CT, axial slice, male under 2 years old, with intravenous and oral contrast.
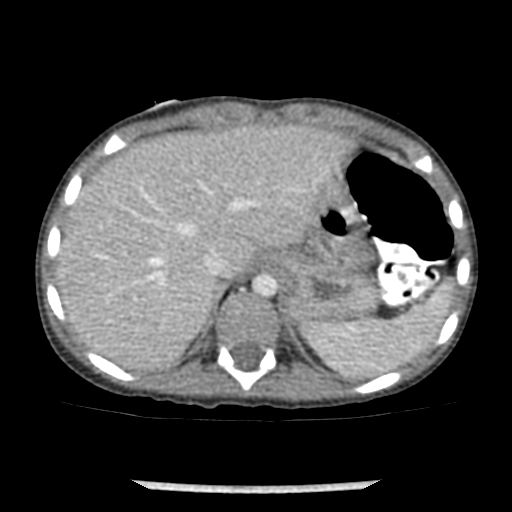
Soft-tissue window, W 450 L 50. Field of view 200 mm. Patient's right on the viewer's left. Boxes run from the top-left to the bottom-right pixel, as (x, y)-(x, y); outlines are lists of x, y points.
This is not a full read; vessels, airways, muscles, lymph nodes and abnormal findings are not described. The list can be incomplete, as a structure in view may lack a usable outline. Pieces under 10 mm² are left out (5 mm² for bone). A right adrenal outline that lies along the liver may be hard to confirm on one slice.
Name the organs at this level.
Liver, spinal canal, esophagus, stomach, spleen and large intestine.
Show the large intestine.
Outline (364, 147) (391, 152) (428, 177) (443, 198) (455, 232) (454, 252) (441, 267) (438, 281) (421, 297) (395, 307) (386, 306) (382, 300) (376, 275) (378, 255) (368, 228) (342, 180) (344, 161).
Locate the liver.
Outline (256, 125) (316, 128) (339, 134) (357, 144) (343, 157) (333, 181) (319, 194) (303, 238) (280, 245) (257, 245) (243, 263) (217, 253) (206, 254) (202, 259) (203, 267) (215, 279) (211, 306) (203, 325) (171, 366) (136, 369) (93, 350) (72, 327) (57, 283) (57, 262) (66, 219) (84, 185) (109, 160) (150, 138).
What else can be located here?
Spinal canal: (233, 342)-(261, 366)
Esophagus: (262, 249)-(291, 265)
Stomach: outline (331, 186) (346, 194) (363, 224) (368, 255) (360, 270) (375, 285) (378, 304) (372, 312) (359, 316) (297, 319) (290, 312) (290, 299) (297, 286) (293, 265) (295, 262) (319, 263) (324, 259) (314, 238) (314, 217) (321, 194)
Spleen: outline (447, 276) (454, 279) (454, 284) (440, 329) (418, 353) (383, 373) (362, 379) (339, 374) (326, 364) (298, 329) (302, 321) (395, 318) (413, 306) (423, 304)
Skeleton: (47, 227)-(60, 256); (47, 285)-(64, 319); (64, 175)-(81, 204); (88, 353)-(132, 380); (104, 135)-(125, 154); outline (222, 347) (224, 347) (227, 350) (233, 360) (233, 367) (242, 372) (258, 371) (260, 369) (260, 362) (268, 349) (270, 349) (273, 352) (275, 364) (273, 367) (268, 369) (261, 375) (248, 389) (244, 389) (239, 381) (222, 365) (219, 364) (218, 359); (356, 373)-(399, 393); (415, 156)-(431, 172); (437, 313)-(457, 343); (448, 200)-(462, 227); (457, 258)-(469, 284)
Outer skin contour: outline (215, 95) (264, 99) (318, 97) (351, 103) (403, 124) (425, 140) (444, 162) (462, 193) (471, 219) (477, 250) (477, 282) (459, 339) (446, 358) (422, 380) (381, 399) (330, 409) (197, 408) (106, 391) (78, 375) (53, 349) (38, 310) (35, 255) (44, 214) (63, 174) (94, 138) (116, 122) (163, 102)